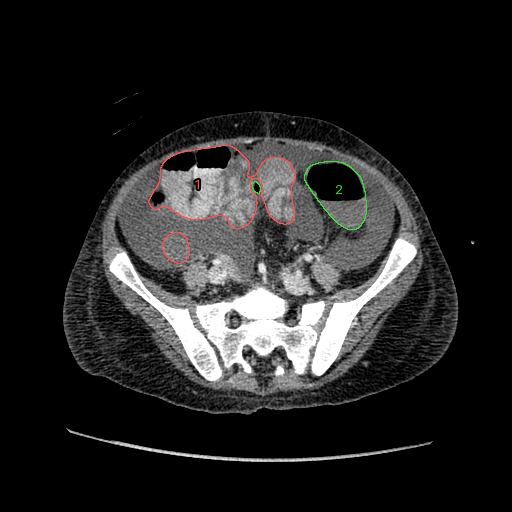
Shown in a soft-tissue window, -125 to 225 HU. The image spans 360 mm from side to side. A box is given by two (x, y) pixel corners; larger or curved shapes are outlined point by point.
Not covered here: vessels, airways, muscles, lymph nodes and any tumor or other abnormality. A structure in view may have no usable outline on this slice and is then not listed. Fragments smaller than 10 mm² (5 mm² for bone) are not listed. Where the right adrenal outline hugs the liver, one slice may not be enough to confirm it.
Pediatric CT, axial slice, boy, 12 years old.
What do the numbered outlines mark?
1: small intestine
2: large intestine
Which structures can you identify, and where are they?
Small intestine: outline (220, 145) (234, 147) (248, 160) (249, 177) (267, 158) (280, 157) (291, 164) (295, 174) (291, 186) (294, 209) (291, 222) (279, 223) (269, 215) (261, 195) (262, 185) (257, 178) (250, 182) (250, 189) (256, 196) (256, 210) (244, 227) (232, 227) (221, 215) (190, 219) (166, 206) (157, 209) (150, 206) (148, 200) (158, 184) (160, 167) (167, 158) (182, 151); (162, 232)-(189, 263); 45.5 cm²
Large intestine: (252, 181)-(260, 193); outline (324, 161) (343, 162) (349, 165) (362, 180) (365, 191) (366, 214) (363, 222) (356, 229) (347, 229) (338, 224) (323, 208) (304, 180) (304, 174) (310, 165); 15.4 cm²
Bones: outline (122, 252) (127, 256) (145, 288) (156, 299) (173, 308) (187, 309) (193, 326) (203, 335) (213, 350) (221, 370) (218, 378) (215, 380) (207, 379) (191, 361) (168, 320) (110, 270) (109, 267) (114, 258); outline (260, 288) (283, 300) (283, 313) (273, 319) (289, 328) (300, 324) (303, 306) (322, 301) (324, 303) (317, 321) (308, 325) (317, 336) (315, 343) (308, 349) (308, 359) (301, 373) (296, 371) (282, 345) (276, 345) (261, 354) (248, 343) (244, 344) (241, 358) (250, 368) (249, 373) (240, 362) (226, 366) (220, 349) (200, 323) (197, 306) (220, 302) (232, 304) with a hole (231, 307) (255, 320) (235, 330) (225, 327) (224, 314); (276, 366)-(283, 374); outline (398, 239) (402, 239) (414, 247) (416, 251) (414, 256) (359, 309) (351, 321) (335, 359) (321, 374) (317, 375) (312, 369) (312, 363) (330, 310) (335, 303) (343, 303) (358, 298) (372, 285) (385, 267)
Skin surface: outline (255, 111) (306, 116) (334, 124) (381, 154) (413, 189) (447, 263) (457, 295) (457, 324) (451, 342) (439, 360) (424, 372) (378, 393) (337, 405) (261, 409) (250, 413) (207, 413) (174, 405) (94, 375) (75, 360) (64, 332) (64, 294) (90, 224) (113, 182) (138, 155) (169, 133) (204, 118)